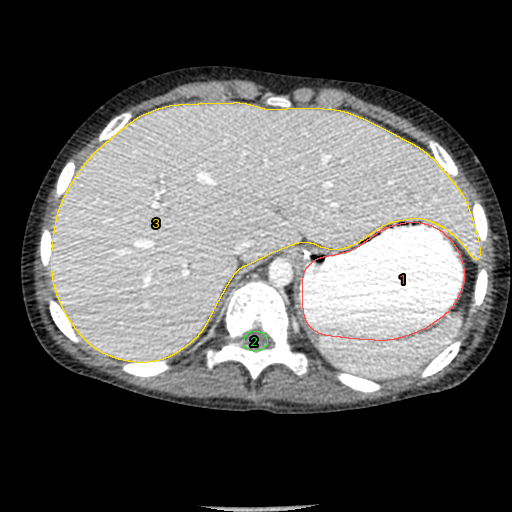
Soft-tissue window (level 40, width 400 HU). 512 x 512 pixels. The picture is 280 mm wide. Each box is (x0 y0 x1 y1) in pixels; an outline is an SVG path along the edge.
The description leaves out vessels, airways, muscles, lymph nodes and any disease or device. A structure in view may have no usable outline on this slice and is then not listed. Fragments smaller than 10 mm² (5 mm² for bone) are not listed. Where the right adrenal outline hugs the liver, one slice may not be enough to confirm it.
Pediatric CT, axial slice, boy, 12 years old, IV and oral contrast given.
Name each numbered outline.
1: stomach
2: spinal canal
3: liver
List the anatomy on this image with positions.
The liver is at outline M233 102L265 109L340 110L363 118L419 147L437 162L465 198L479 241V258H473L446 229L420 218L393 221L359 242L340 249L299 242L240 268L229 281L202 331L176 353L159 360L135 362L97 350L78 333L66 316L52 280L54 226L66 191L90 156L137 117L169 105Z. Spinal canal: (243 331 267 351). Stomach at outline M405 222L424 223L439 229L460 254L464 282L449 311L424 329L387 340L331 336L313 330L307 324L302 308L305 268L317 258L348 251L378 231Z. Esophagus: (303 250 311 258). Spleen at outline M454 312H458L462 317V325L455 336L416 368L393 379L374 380L341 371L324 357L317 345L318 339L325 335L367 343L398 342L430 330Z. Skeleton at (40 231 52 265); outline M51 302L56 303L63 311L77 338L76 341L68 337L54 321L50 311Z; outline M69 163H72L74 166L72 178L66 189L60 194H58L57 184L59 177L63 169Z; outline M123 114L130 115L125 124L110 137L101 140L99 138L100 135L109 123Z; (124 361 166 376); outline M251 282L262 284L281 297L287 316L285 343L290 352L304 356L307 363L303 373L298 374L281 362L268 364L254 378L247 367L238 360L227 359L215 362L211 367L208 365L207 353L211 351L216 354L225 346L234 345L253 352L271 350L276 346V342L263 329L260 321L255 320L250 329L235 336H232L227 328L229 299L235 290Z; (268 98 289 107); outline M343 374H349L355 377L369 380L376 384L378 388L369 392L354 389L346 385L340 379V376Z; outline M456 342H458L459 345L458 350L453 358L445 366L435 373L424 376L423 373L433 359L437 357L447 347Z; outline M431 142L438 144L450 157L457 169V172L454 175L448 173L437 161L433 153V150L430 146Z; (473 204 487 240); (475 270 487 304). Outer skin contour: outline M195 66H232L383 86L421 102L462 136L491 182L510 230L511 252L510 299L491 350L471 375L443 391L382 405L325 413L284 414L209 409L147 397L71 371L46 352L28 319L21 281L24 232L44 176L70 136L107 100L151 76Z.